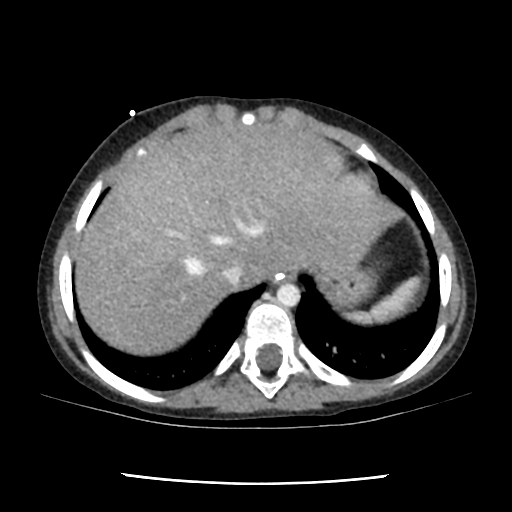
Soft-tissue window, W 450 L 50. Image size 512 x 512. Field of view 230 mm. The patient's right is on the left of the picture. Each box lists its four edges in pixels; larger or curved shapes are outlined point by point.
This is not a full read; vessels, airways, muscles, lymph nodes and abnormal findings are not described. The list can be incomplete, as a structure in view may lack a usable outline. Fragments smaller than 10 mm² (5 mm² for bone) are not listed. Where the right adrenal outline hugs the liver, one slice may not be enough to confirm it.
Pediatric CT, axial slice, 3 y, girl, contrast-enhanced.
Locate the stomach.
At left=316, top=259, right=386, bottom=309; about 4.5 cm² on this slice.
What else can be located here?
- Liver: outline (221, 125) (276, 125) (320, 137) (333, 144) (322, 149) (320, 158) (329, 185) (338, 196) (362, 201) (373, 199) (378, 194) (405, 214) (376, 238) (358, 265) (348, 273) (332, 276) (304, 266) (280, 268) (242, 288) (243, 267) (238, 263) (228, 264) (219, 270) (219, 274) (230, 285) (230, 292) (213, 307) (186, 341) (152, 355) (115, 347) (90, 326) (78, 301) (75, 264) (80, 235) (116, 179) (130, 164) (171, 138); about 90.8 cm² on this slice
- Right lung: outline (260, 287) (260, 293) (249, 303) (239, 332) (223, 356) (204, 374) (192, 379) (185, 377) (185, 368) (181, 371) (180, 380) (171, 373) (167, 383) (159, 386) (146, 385) (122, 377) (95, 355) (83, 333) (84, 325) (102, 344) (119, 354) (117, 358) (122, 361) (124, 358) (144, 362) (172, 359) (195, 345) (214, 317) (230, 300); about 9.5 cm² on this slice
- Spinal canal: left=257, top=345, right=280, bottom=370
- Esophagus: left=271, top=271, right=294, bottom=284
- Left lung: outline (307, 280) (337, 325) (335, 334) (340, 342) (344, 338) (343, 330) (352, 328) (357, 332) (380, 332) (410, 322) (424, 309) (434, 285) (437, 310) (433, 330) (423, 348) (405, 366) (386, 375) (366, 375) (364, 371) (368, 369) (368, 364) (364, 363) (360, 367) (351, 351) (347, 352) (350, 366) (345, 361) (344, 366) (328, 363) (308, 346) (296, 322) (302, 298) (308, 293) with a hole (317, 335) (330, 337) (338, 344) (342, 356) (331, 361); outline (378, 169) (381, 169) (387, 175) (390, 176) (407, 193) (414, 207) (415, 215) (413, 215) (406, 206) (397, 201) (389, 193) (383, 190) (380, 183) (380, 178) (377, 173); about 12.4 cm² on this slice
- Heart: outline (327, 147) (334, 148) (343, 155) (343, 168) (346, 172) (362, 172) (368, 175) (375, 184) (376, 194) (372, 197) (362, 199) (348, 199) (342, 197) (331, 184) (324, 167) (322, 155); about 3.2 cm² on this slice
- Spleen: outline (413, 275) (418, 275) (421, 279) (419, 295) (412, 307) (395, 319) (378, 324) (361, 324) (350, 321) (340, 315) (341, 312) (346, 310) (368, 310) (375, 302) (390, 292) (403, 280); about 3.7 cm² on this slice
- Skeleton: left=59, top=255, right=72, bottom=319; outline (99, 181) (101, 182) (99, 193) (86, 218) (85, 223) (78, 231) (76, 230) (75, 226) (78, 212) (91, 189); outline (83, 351) (86, 351) (102, 366) (119, 378) (143, 389) (153, 396) (161, 398) (162, 401) (154, 402) (141, 400) (116, 389) (104, 381) (92, 369); left=216, top=343, right=239, bottom=374; outline (262, 304) (276, 305) (286, 313) (291, 326) (293, 354) (303, 367) (302, 371) (290, 373) (270, 398) (241, 370) (245, 358) (245, 342) (249, 336) (247, 331) (248, 320) (252, 311) with a hole (265, 343) (277, 344) (281, 348) (282, 354) (282, 362) (271, 380) (261, 374) (255, 360) (255, 350); left=242, top=114, right=254, bottom=124; outline (301, 344) (322, 363) (344, 376) (349, 382) (349, 384) (333, 384) (318, 377) (306, 360) (300, 354) (299, 347); left=357, top=144, right=376, bottom=161; outline (442, 325) (444, 325) (445, 327) (443, 337) (434, 354) (412, 376) (397, 383) (394, 383) (421, 354) (437, 329); left=411, top=190, right=434, bottom=233; left=439, top=254, right=451, bottom=305
- Outer skin contour: outline (196, 96) (289, 98) (327, 106) (377, 129) (420, 167) (447, 204) (462, 233) (475, 278) (471, 331) (460, 355) (440, 378) (407, 397) (338, 415) (231, 422) (176, 419) (125, 407) (95, 393) (65, 369) (46, 338) (38, 307) (40, 259) (58, 206) (88, 157) (128, 117) (158, 104)